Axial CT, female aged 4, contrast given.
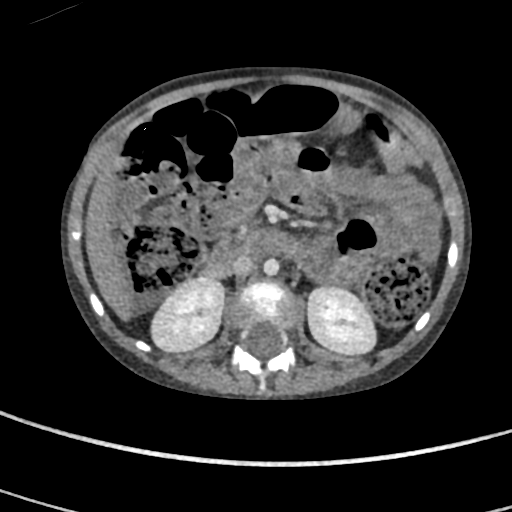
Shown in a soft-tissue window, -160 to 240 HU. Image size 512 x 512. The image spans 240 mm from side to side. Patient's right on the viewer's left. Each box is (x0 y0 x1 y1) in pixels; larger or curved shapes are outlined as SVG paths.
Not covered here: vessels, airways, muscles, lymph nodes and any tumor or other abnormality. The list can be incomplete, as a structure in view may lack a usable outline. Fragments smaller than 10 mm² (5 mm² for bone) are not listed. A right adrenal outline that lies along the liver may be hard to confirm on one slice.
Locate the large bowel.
Outline M275 82L322 86L334 91L343 102L363 114L379 112L416 149L423 165H411L403 173H391L371 139L359 129L339 133L327 128L314 132L241 137L234 151L228 210L218 239L192 276L152 308L131 317L130 293L105 223L106 207L113 191L116 150L129 131L158 108L219 87H234L257 95Z; outline M393 255L417 259L431 275V294L427 305L413 322L403 327H388L378 322L360 296L362 280L368 269L383 258Z; area 71.4 cm².
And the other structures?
Liver: outline M96 179H102L111 186L105 204L103 222L111 251L129 297L126 319L117 315L102 296L88 260L86 221Z; area 6.8 cm²
Right kidney: outline M197 277L213 278L224 289L219 327L208 341L193 349L163 351L151 338L152 318L175 289Z; area 9.2 cm²
Small bowel: outline M284 136L320 146L337 160L351 166L374 165L379 174L402 176L411 172L430 187L441 209L442 226L441 247L433 273L415 256L389 254L366 268L359 289L355 291L337 284H314L288 255L281 252L260 261L249 255H240L228 276L199 275L228 223L240 142Z with a hole M267 197L310 217L332 215L338 224L324 235L295 233L274 226L259 229L253 218Z; area 48.4 cm²
Vertebral canal: (249 322 282 356)
Left kidney: outline M326 286L339 287L351 292L363 305L376 333V341L370 351L361 354H342L324 347L314 338L308 321V297L314 289Z; area 8.1 cm²
Bone: (91 294 103 315); outline M237 346L259 362V368L261 371L260 373H252L247 369L241 370L239 368V364L233 362L235 349Z; (245 284 282 315); (268 348 294 370); (416 313 429 329); (448 244 457 266)
Body surface (skin): outline M252 66L333 70L382 84L409 101L431 122L460 172L471 217L470 259L461 296L429 350L407 371L387 383L346 395L291 401L228 399L179 391L138 375L112 356L91 332L71 295L61 254L62 206L68 186L95 134L128 103L165 82L201 72Z